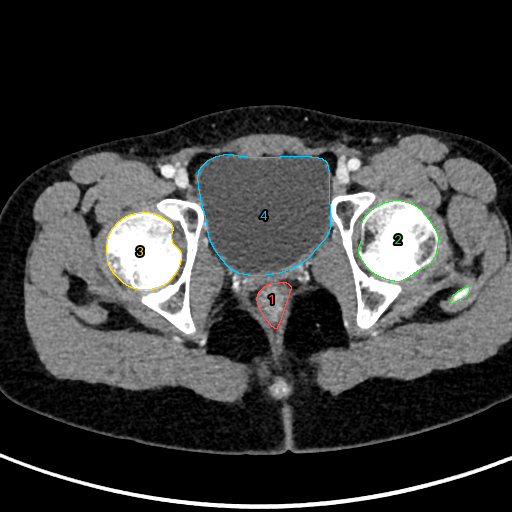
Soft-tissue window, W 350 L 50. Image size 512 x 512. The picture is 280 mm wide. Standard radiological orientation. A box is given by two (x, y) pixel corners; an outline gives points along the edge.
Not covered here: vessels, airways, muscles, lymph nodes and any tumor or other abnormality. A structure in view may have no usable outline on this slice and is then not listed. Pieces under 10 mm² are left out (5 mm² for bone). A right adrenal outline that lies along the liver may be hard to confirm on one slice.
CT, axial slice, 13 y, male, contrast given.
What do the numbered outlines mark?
1: rectum
2: left femoral head
3: right femoral head
4: urinary bladder
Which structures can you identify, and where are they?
Right femoral head: outline (141, 212) (153, 213) (169, 221) (173, 227) (172, 242) (181, 252) (179, 267) (172, 278) (164, 285) (152, 289) (137, 289) (126, 285) (112, 272) (107, 261) (106, 244) (111, 229) (125, 216)
Urinary bladder: outline (223, 154) (311, 156) (327, 162) (330, 229) (307, 259) (285, 271) (265, 275) (238, 273) (224, 263) (208, 237) (197, 181) (200, 167) (207, 160)
Rectum: (256, 282)-(291, 328)
Left femoral head: outline (392, 200) (409, 202) (420, 208) (438, 235) (437, 250) (431, 263) (401, 281) (374, 274) (358, 254) (362, 219) (374, 207); (449, 286)-(469, 304)
Other bones: outline (168, 199) (192, 202) (197, 204) (203, 213) (203, 223) (197, 238) (197, 248) (189, 276) (189, 311) (194, 327) (194, 330) (190, 333) (182, 331) (160, 313) (142, 302) (144, 296) (173, 285) (180, 278) (186, 264) (188, 241) (184, 229) (178, 219) (166, 215) (157, 206) (163, 200); outline (364, 192) (373, 194) (374, 198) (353, 223) (350, 236) (353, 258) (359, 269) (369, 278) (372, 277) (375, 280) (400, 287) (397, 295) (374, 323) (367, 328) (360, 327) (357, 322) (358, 304) (354, 274) (343, 245) (344, 241) (340, 229) (331, 215) (331, 203) (334, 198)
Skin surface: outline (262, 104) (299, 106) (350, 118) (388, 120) (453, 132) (483, 142) (510, 158) (510, 403) (446, 429) (355, 451) (325, 455) (212, 457) (152, 449) (84, 433) (33, 415) (2, 397) (1, 203) (35, 170) (67, 154) (111, 140) (170, 128) (213, 112)